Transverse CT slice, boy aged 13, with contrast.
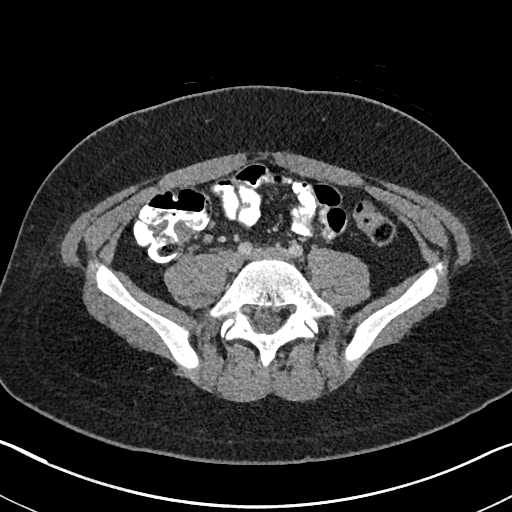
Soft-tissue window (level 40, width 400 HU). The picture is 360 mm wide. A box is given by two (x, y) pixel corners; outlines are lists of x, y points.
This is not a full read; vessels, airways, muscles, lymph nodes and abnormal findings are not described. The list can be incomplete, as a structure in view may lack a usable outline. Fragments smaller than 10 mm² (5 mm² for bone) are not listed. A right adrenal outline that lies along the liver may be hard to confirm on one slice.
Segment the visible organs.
Large intestine: outline (181, 188) (200, 190) (211, 198) (213, 204) (209, 222) (205, 228) (189, 237) (183, 251) (175, 259) (166, 263) (157, 263) (136, 242) (133, 227) (140, 208) (148, 199) (159, 192); (352, 197)-(398, 247). Small intestine at outline (255, 162) (263, 163) (272, 172) (280, 172) (297, 180) (321, 182) (338, 188) (342, 193) (342, 206) (348, 214) (344, 234) (327, 241) (321, 237) (293, 232) (288, 210) (292, 200) (291, 187) (285, 184) (265, 184) (255, 189) (261, 195) (261, 215) (249, 231) (238, 221) (227, 220) (209, 186) (214, 180) (232, 176) (244, 166). Bones at outline (100, 266) (109, 270) (139, 304) (173, 322) (187, 332) (187, 342) (197, 358) (197, 364) (194, 367) (186, 367) (177, 361) (161, 336) (149, 323) (98, 287) (96, 274); outline (263, 260) (276, 260) (293, 266) (333, 311) (332, 314) (325, 313) (312, 318) (317, 331) (304, 321) (313, 335) (297, 336) (281, 344) (267, 365) (262, 363) (260, 350) (249, 339) (226, 338) (225, 334) (221, 334) (225, 321) (233, 320) (225, 330) (226, 333) (235, 324) (236, 311) (216, 316) (211, 313) (240, 272) (252, 262) with a hole (244, 303) (268, 304) (272, 307) (294, 303) (297, 309) (275, 333) (256, 334) (238, 310); outline (431, 268) (434, 269) (437, 277) (432, 291) (387, 322) (366, 350) (357, 358) (351, 360) (347, 359) (346, 349) (354, 338) (360, 324) (372, 314) (401, 297). Skin surface: outline (255, 85) (346, 92) (393, 106) (436, 132) (483, 179) (511, 225) (510, 394) (435, 433) (372, 453) (290, 465) (217, 465) (129, 451) (97, 441) (32, 411) (1, 387) (1, 275) (10, 260) (28, 207) (52, 169) (85, 137) (119, 116) (195, 92).